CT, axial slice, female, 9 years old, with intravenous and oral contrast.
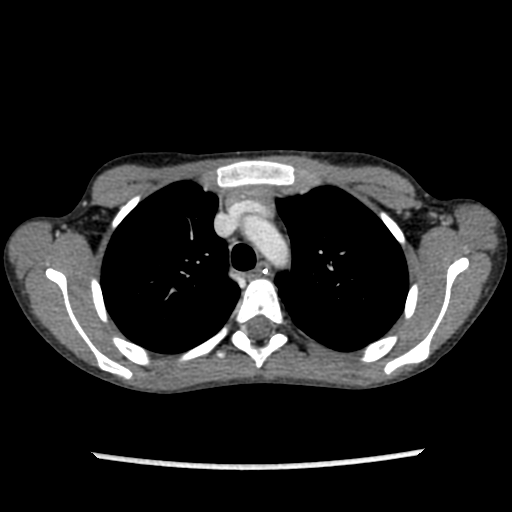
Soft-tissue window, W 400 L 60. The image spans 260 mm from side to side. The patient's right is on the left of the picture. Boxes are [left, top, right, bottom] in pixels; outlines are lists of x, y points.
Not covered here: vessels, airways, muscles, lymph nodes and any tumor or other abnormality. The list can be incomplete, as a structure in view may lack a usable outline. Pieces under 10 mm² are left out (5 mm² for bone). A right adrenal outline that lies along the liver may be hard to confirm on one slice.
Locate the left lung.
Outline 323,185 344,190 370,209 400,245 407,264 408,289 400,316 381,337 353,351 329,348 299,329 286,311 274,281 276,275 286,270 291,262 290,240 278,214 276,200 304,194; 42.7 cm².
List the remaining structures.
- Spinal canal: [247, 315, 271, 340]
- Right lung: outline 181,181 193,182 217,198 213,230 225,241 230,252 237,244 250,247 255,254 255,264 245,270 231,264 228,267 227,276 239,288 239,297 214,334 184,351 160,353 128,338 111,317 102,293 102,263 110,239 120,223 143,200; 46.4 cm²
- Thymus: [220, 185, 273, 206]; 2.1 cm²
- Esophagus: [246, 261, 271, 278]
- Bones: outline 49,268 54,269 65,276 69,306 79,326 90,342 100,353 108,359 129,370 131,372 131,375 128,378 123,375 102,369 99,366 95,354 76,329 69,316 61,288 45,274 46,270; [91, 280, 106, 321]; outline 135,197 139,198 136,204 114,226 114,219 120,210; outline 116,337 141,348 145,352 147,362 144,364 136,363 124,355 114,343 113,339; outline 224,329 225,334 206,353 189,359 182,358 188,352 208,341; [217, 161, 294, 186]; outline 237,331 241,331 245,334 250,341 250,346 258,353 261,349 265,348 269,344 272,336 276,334 283,335 286,338 286,340 284,343 267,355 261,363 261,365 258,367 256,365 256,361 247,352 234,344 232,337; [237, 280, 281, 322]; outline 388,337 395,337 396,339 393,345 386,353 373,361 365,361 363,359 367,348 371,344; [381, 213, 403, 241]; outline 460,258 466,258 468,260 468,265 464,270 457,274 452,282 446,310 432,335 429,343 427,356 418,362 404,363 389,373 386,373 384,368 388,362 407,353 420,343 430,332 438,318 444,302 447,284 447,270 455,261; [405, 285, 417, 317]
- Skin surface: outline 245,150 366,153 399,166 436,196 469,199 484,205 498,218 510,240 510,258 495,291 463,336 438,361 407,379 368,389 242,384 181,393 142,392 91,375 43,339 25,316 1,269 1,248 19,225 32,218 58,215 69,210 94,174 120,156 140,152